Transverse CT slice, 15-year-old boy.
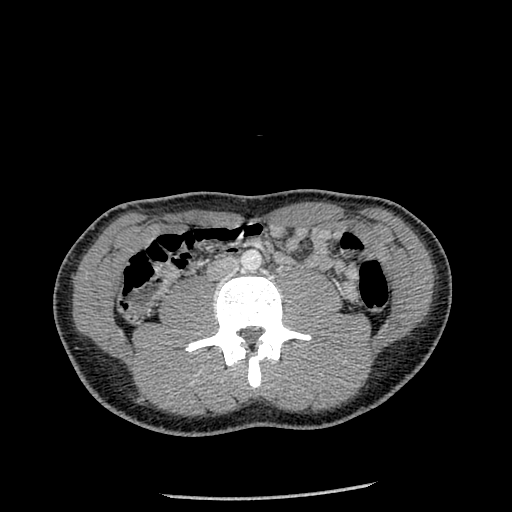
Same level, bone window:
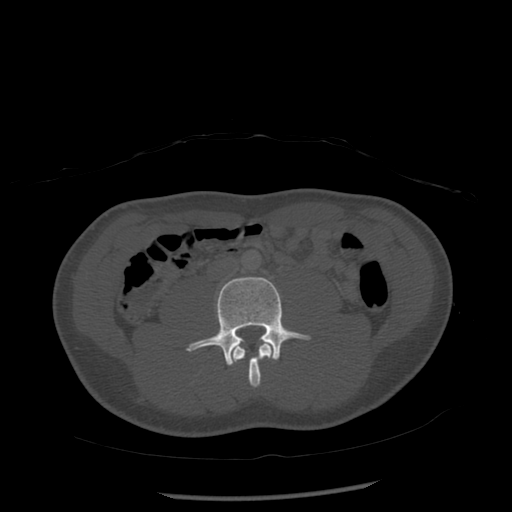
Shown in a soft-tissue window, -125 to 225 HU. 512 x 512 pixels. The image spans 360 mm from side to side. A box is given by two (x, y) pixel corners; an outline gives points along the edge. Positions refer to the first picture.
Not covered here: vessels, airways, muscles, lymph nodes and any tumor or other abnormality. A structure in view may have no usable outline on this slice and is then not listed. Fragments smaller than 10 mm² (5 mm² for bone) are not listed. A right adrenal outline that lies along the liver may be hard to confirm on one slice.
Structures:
Large intestine: outline (138, 249) (142, 249) (148, 255) (163, 276) (165, 286) (154, 311) (141, 323) (132, 325) (118, 313) (116, 297) (124, 264); outline (342, 231) (350, 231) (355, 233) (364, 243) (366, 247) (365, 253) (342, 253) (338, 255) (333, 254) (330, 248) (331, 244) (337, 235); outline (371, 256) (376, 257) (383, 266) (390, 290) (388, 303) (377, 313) (370, 313) (366, 311) (358, 297) (358, 263) (362, 259)
Small intestine: outline (253, 221) (286, 227) (335, 226) (337, 230) (327, 250) (334, 257) (355, 257) (358, 302) (348, 298) (342, 286) (344, 278) (332, 268) (322, 273) (309, 266) (281, 264) (262, 243) (256, 241) (244, 241) (239, 255) (200, 253) (197, 269) (170, 284) (145, 250) (150, 240) (164, 232) (194, 227) (232, 227)
Bones: outline (246, 276) (268, 279) (280, 295) (282, 325) (309, 337) (287, 339) (282, 343) (276, 359) (260, 359) (258, 365) (261, 378) (255, 387) (248, 380) (248, 363) (258, 352) (260, 337) (264, 332) (261, 326) (249, 325) (236, 332) (242, 339) (241, 346) (245, 354) (230, 365) (217, 345) (187, 350) (191, 343) (218, 332) (218, 292) (231, 279)
Skin surface: outline (304, 188) (374, 196) (395, 202) (423, 222) (441, 245) (451, 274) (451, 306) (437, 344) (415, 375) (376, 407) (342, 423) (317, 429) (249, 427) (197, 437) (171, 435) (132, 423) (98, 402) (80, 380) (66, 353) (52, 306) (58, 271) (80, 235) (107, 210) (133, 200) (187, 192) (253, 196)